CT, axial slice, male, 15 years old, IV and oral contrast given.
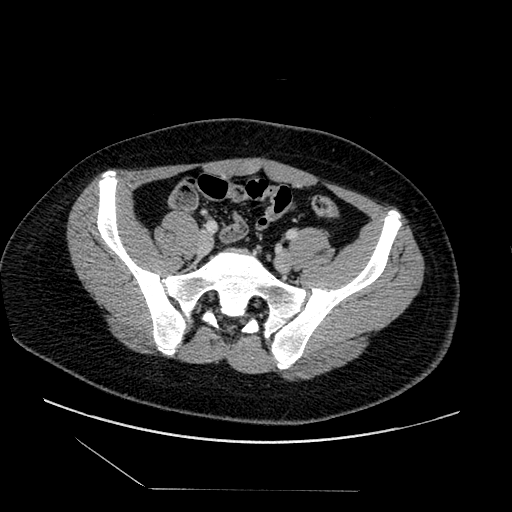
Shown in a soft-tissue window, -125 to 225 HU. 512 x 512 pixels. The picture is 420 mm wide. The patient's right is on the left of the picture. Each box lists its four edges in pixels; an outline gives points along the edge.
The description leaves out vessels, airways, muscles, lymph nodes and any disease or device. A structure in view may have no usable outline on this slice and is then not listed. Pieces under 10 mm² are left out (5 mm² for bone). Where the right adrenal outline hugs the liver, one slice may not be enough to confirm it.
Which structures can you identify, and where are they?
- Small intestine: outline (201, 172) (219, 176) (236, 184) (244, 184) (248, 180) (258, 177) (266, 178) (272, 185) (287, 184) (294, 195) (293, 205) (286, 213) (262, 229) (255, 228) (254, 224) (266, 210) (268, 206) (266, 200) (232, 201) (223, 199) (217, 202) (199, 191) (199, 202) (193, 209) (168, 207) (166, 199) (178, 182) (184, 176) (195, 176); outline (233, 209) (236, 209) (245, 219) (249, 227) (249, 231) (245, 236) (231, 243) (223, 244) (219, 239) (219, 232) (224, 226) (234, 221) (231, 215)
- Large intestine: outline (315, 194) (322, 194) (326, 196) (336, 205) (338, 210) (338, 216) (336, 218) (333, 216) (321, 216) (314, 210) (311, 200)
- Bones: outline (108, 171) (115, 173) (113, 177) (116, 180) (116, 228) (122, 247) (138, 267) (159, 276) (168, 301) (184, 321) (185, 326) (180, 340) (171, 354) (159, 349) (154, 339) (151, 314) (135, 276) (106, 243) (98, 229) (99, 183); outline (227, 252) (251, 256) (277, 280) (305, 291) (299, 310) (284, 317) (283, 323) (267, 337) (264, 324) (270, 316) (270, 307) (265, 297) (252, 295) (247, 300) (243, 313) (233, 316) (222, 311) (220, 295) (212, 288) (197, 298) (186, 315) (162, 281) (169, 276) (194, 272) (219, 254); left=203, top=313, right=217, bottom=327; left=242, top=319, right=258, bottom=332; outline (391, 210) (399, 214) (398, 220) (401, 224) (391, 244) (382, 272) (371, 283) (338, 302) (311, 333) (301, 355) (287, 367) (280, 368) (272, 351) (276, 334) (304, 310) (313, 288) (326, 291) (339, 289) (360, 274) (374, 252) (384, 219)
- Skin surface: outline (214, 118) (263, 120) (340, 136) (387, 162) (426, 197) (437, 213) (453, 251) (459, 279) (459, 305) (449, 347) (422, 380) (378, 405) (326, 421) (293, 427) (251, 425) (174, 413) (117, 397) (45, 362) (18, 343) (2, 295) (0, 256) (29, 210) (72, 167) (98, 150) (168, 126)